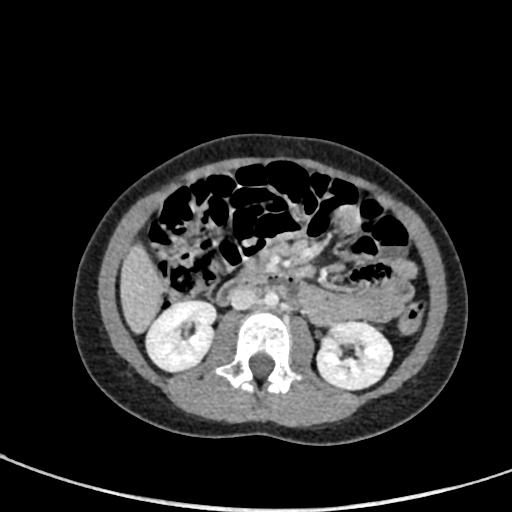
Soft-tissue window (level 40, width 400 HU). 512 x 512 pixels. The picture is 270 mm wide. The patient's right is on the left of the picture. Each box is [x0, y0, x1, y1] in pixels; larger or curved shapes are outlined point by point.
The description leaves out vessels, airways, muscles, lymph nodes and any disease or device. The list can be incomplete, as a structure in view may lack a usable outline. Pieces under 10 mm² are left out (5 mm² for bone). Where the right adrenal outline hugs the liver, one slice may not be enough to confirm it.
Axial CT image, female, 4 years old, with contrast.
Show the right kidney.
Outline 190,300 202,300 215,308 216,317 211,324 214,331 213,339 205,355 195,366 176,373 164,371 155,364 147,352 146,334 164,310 173,304.
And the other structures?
- Spinal canal: [250, 353, 273, 377]
- Liver: outline 137,244 141,245 147,254 164,287 158,310 150,325 141,333 135,333 129,326 121,300 121,276 124,260 128,252
- Duodenum: outline 265,273 279,273 297,279 300,282 300,287 295,298 292,300 286,300 274,291 268,291 264,295 258,296 249,287 241,287 235,289 231,293 230,301 227,305 223,306 216,303 216,296 226,282 230,280 249,278
- Small intestine: outline 276,158 294,160 360,187 406,226 410,234 410,258 417,265 418,272 414,297 404,304 395,318 387,322 345,319 317,326 304,309 297,307 303,282 288,270 305,264 315,268 310,281 320,288 340,294 357,294 362,289 360,284 351,283 347,278 356,263 347,251 356,233 344,232 337,223 315,239 302,237 273,244 226,275 209,252 184,250 171,258 153,255 147,240 147,227 159,203 172,190 206,174 with a hole 208,230 213,230 216,236 202,239 199,235
- Large intestine: outline 184,252 209,254 219,267 219,281 205,299 184,299 171,303 162,309 162,301 166,289 156,263 161,259 175,259; [398, 300, 426, 335]
- Left kidney: outline 341,322 360,322 373,327 386,339 392,350 392,358 385,372 377,381 363,389 350,390 332,385 323,378 318,369 317,355 321,342 329,329
- Bones: outline 255,314 270,314 279,319 286,328 289,337 287,361 289,369 295,377 284,392 274,392 269,389 271,383 269,376 274,369 275,362 263,349 254,352 248,359 251,372 251,378 248,382 250,389 234,386 217,371 234,361 240,329 245,321
- Skin surface: outline 235,134 303,136 353,148 375,159 407,183 445,227 459,257 466,283 465,337 455,368 442,390 423,410 402,424 373,437 337,445 307,445 259,435 222,438 181,435 160,429 124,410 98,387 88,373 74,337 72,304 78,266 98,223 131,184 156,166 198,144